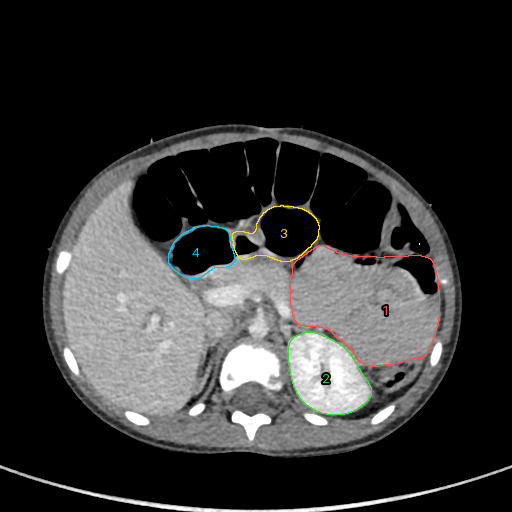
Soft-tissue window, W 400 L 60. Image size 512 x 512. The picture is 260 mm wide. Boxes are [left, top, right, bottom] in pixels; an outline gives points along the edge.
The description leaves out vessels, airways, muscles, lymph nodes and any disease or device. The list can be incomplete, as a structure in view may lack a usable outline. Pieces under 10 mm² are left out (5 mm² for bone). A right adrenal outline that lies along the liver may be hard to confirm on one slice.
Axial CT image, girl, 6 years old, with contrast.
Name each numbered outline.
1: small intestine
2: left kidney
3: stomach
4: duodenum
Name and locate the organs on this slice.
- Liver: outline 126,181 130,183 128,208 134,229 181,285 198,297 205,313 197,370 189,398 179,409 164,414 140,413 103,394 80,366 65,328 64,286 78,237 97,207
- Large intestine: outline 256,136 285,138 361,165 400,201 428,240 431,253 340,251 324,242 317,216 307,207 295,204 273,204 257,215 238,221 185,227 166,242 153,241 139,230 132,216 130,194 137,176 148,164 173,152; outline 411,360 419,360 421,362 421,367 414,378 403,387 394,391 385,391 377,385 376,377 379,372 390,366 398,365
- Duodenum: outline 204,225 222,227 229,232 236,260 229,266 215,267 198,278 184,277 170,266 168,253 173,242 181,234 192,228
- Right adrenal gland: outline 214,338 214,357 208,377 203,388 197,394 195,394 195,387 199,374 201,355 204,343 208,339
- Pancreas: outline 253,263 271,264 282,272 285,276 288,288 287,301 276,301 260,286 255,284 230,282 219,285 216,284 212,278 211,273 213,270
- Stomach: outline 280,205 302,208 311,213 319,225 317,239 301,255 290,261 280,261 266,255 239,258 234,250 232,233 235,231 252,233 262,213 273,206
- Spinal canal: outline 247,382 257,383 265,391 265,404 258,411 242,411 236,407 233,402 233,395 235,390 239,386
- Left adrenal gland: [278, 321, 305, 341]
- Left kidney: outline 304,332 326,336 350,353 371,387 371,395 364,404 348,413 326,414 312,409 299,398 290,375 288,345 294,336
- Small intestine: outline 318,245 352,256 421,255 432,260 438,280 439,317 435,335 424,357 392,364 365,365 329,330 300,325 294,320 290,305 291,267
- Bones: [56, 252, 70, 271]; [64, 350, 77, 372]; [126, 412, 147, 425]; [190, 404, 203, 415]; outline 243,344 252,346 255,348 262,348 272,353 276,357 279,366 279,371 276,375 272,375 268,380 268,382 272,386 277,385 276,387 264,385 258,381 249,380 229,390 224,389 220,381 220,376 224,361 228,354 233,349; outline 235,412 241,412 248,416 264,414 269,418 269,421 267,423 260,425 255,431 254,435 250,438 244,427 232,419 232,416; [306, 414, 325, 425]; [373, 406, 392, 423]; [431, 344, 441, 363]
- Skin surface: outline 220,125 303,129 357,148 403,177 431,206 447,233 461,287 461,318 453,356 438,386 422,407 395,431 371,445 310,457 267,457 252,453 194,455 160,449 128,437 96,416 70,388 54,360 44,328 43,277 50,244 73,199 97,173 122,156 169,136